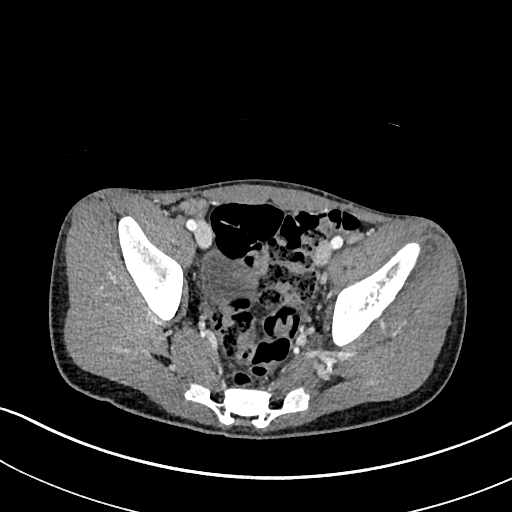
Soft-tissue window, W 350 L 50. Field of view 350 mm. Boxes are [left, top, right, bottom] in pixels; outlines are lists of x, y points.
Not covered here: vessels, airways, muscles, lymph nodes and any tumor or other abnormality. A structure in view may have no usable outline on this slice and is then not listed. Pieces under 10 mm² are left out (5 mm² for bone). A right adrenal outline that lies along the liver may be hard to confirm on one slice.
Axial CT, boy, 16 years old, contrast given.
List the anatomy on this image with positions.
- Small bowel: outline 193,196 201,197 215,206 225,202 249,204 268,202 284,210 278,230 265,240 267,262 257,275 252,275 241,262 226,257 216,248 206,218 191,217 180,211 179,204
- Large bowel: outline 331,208 353,213 362,226 346,239 336,234 327,237 316,248 312,258 318,272 317,288 287,356 261,379 244,369 229,368 208,320 212,309 253,294 269,261 266,241 279,231 287,212 298,209 318,212
- Bladder: [199, 249, 250, 303]
- Rectum: [230, 370, 253, 386]
- Bone: outline 127,216 135,221 152,245 174,260 182,270 180,300 175,313 168,320 163,320 152,311 126,267 119,240 118,225 121,219; outline 192,385 207,389 209,391 209,399 220,405 224,403 225,392 229,389 266,392 270,395 267,405 270,410 280,410 284,406 284,400 287,395 300,388 308,396 307,407 303,410 277,415 264,427 257,427 252,423 253,420 259,417 256,414 241,415 234,412 230,413 234,420 233,422 225,424 220,421 216,412 210,407 186,398 185,394; outline 411,243 417,244 418,254 393,299 357,337 346,344 338,345 332,336 332,320 339,293 375,273
- Body surface (skin): outline 248,179 301,184 381,212 425,218 448,235 463,267 467,310 461,347 453,370 430,401 392,421 345,433 248,441 203,435 156,423 85,395 66,382 52,352 48,300 58,234 72,207 87,195 108,188 175,190